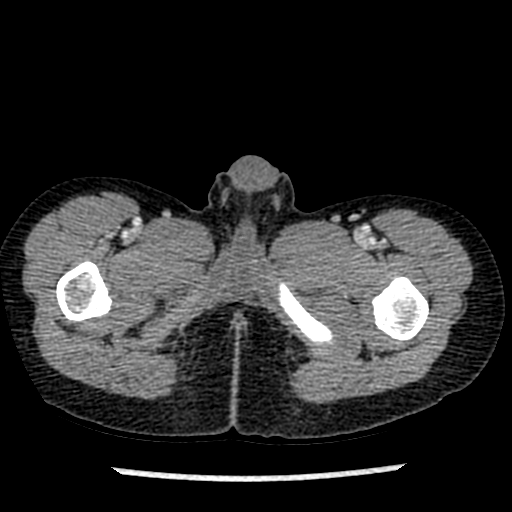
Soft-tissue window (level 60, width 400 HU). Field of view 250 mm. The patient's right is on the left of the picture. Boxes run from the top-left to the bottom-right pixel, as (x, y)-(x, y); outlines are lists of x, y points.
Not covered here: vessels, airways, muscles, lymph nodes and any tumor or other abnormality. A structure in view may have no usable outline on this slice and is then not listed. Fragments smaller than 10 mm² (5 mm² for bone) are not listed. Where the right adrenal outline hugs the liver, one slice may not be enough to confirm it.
Transverse CT slice, 6 y, boy, IV and oral contrast given.
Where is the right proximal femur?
Outline (88, 261) (93, 262) (101, 271) (108, 305) (99, 313) (83, 319) (74, 320) (68, 317) (60, 308) (55, 293) (56, 285) (64, 274).
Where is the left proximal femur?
Outline (397, 278) (405, 278) (425, 299) (427, 304) (427, 314) (422, 326) (408, 339) (396, 337) (382, 330) (376, 322) (374, 313) (374, 300).
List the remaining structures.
- Other bones: outline (282, 284) (284, 284) (287, 287) (300, 305) (312, 317) (329, 330) (331, 337) (328, 340) (313, 341) (293, 322) (293, 320) (285, 312) (280, 302) (280, 286)
- Skin surface: outline (249, 156) (261, 158) (278, 168) (289, 180) (299, 203) (306, 208) (320, 208) (366, 195) (397, 194) (439, 202) (466, 217) (491, 250) (505, 296) (505, 310) (497, 339) (480, 373) (464, 388) (408, 417) (365, 431) (314, 439) (281, 439) (236, 433) (196, 437) (141, 435) (84, 421) (52, 405) (40, 392) (24, 363) (1, 300) (1, 236) (36, 197) (66, 180) (86, 176) (125, 178) (153, 186) (186, 203) (197, 204) (226, 168)